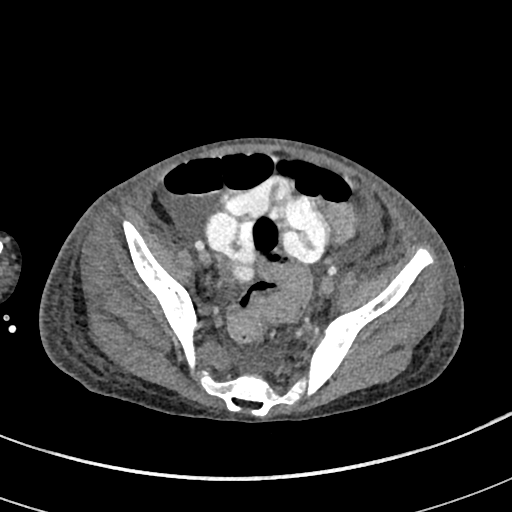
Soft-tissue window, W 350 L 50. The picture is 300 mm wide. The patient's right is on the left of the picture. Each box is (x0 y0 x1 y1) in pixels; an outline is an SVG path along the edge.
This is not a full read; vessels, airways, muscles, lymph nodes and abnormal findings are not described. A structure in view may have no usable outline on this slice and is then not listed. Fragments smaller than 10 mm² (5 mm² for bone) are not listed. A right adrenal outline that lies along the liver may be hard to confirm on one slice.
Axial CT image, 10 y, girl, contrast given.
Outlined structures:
[{"structure": "large intestine", "location": ["outline M243 152H262L269 154L273 159L271 176L252 189H228L206 196H180L168 192L162 185L164 173L175 164L192 158Z", "outline M261 215L269 217L277 225L281 248L307 265L312 274L309 302L302 318L296 324H282L270 328L256 308L237 304L238 297L255 276L256 253L252 229L254 222Z", "outline M280 157L314 162L335 171L350 183L353 190L350 200L355 222V234L351 239L335 247L332 246V227L319 207L310 196L298 193L289 178L276 171V161Z"]},
{"structure": "small intestine", "location": ["outline M274 175L290 180L297 194L311 199L331 229L329 243L318 261L305 262L282 247L280 228L275 220L267 214H260L253 221L250 232L255 258L254 274L245 283L234 277L231 260L208 245L206 227L210 217L222 208V192L250 191Z"]},
{"structure": "gonad (ovary)", "location": ["(218 257 232 276)"]},
{"structure": "rectum", "location": ["(226 306 265 344)"]},
{"structure": "bones", "location": ["outline M124 222H129L135 228L154 259L187 292L191 300L196 324L192 333L194 353L192 366L179 338L165 316L159 300L135 268L124 231Z", "outline M203 370L208 373L215 383L220 384L231 382L244 376L259 379L265 382L279 397L285 396L296 383L304 382V384L298 397L292 403H276L271 406L264 415H256L252 411L261 408L263 405L262 401L233 396L230 399L239 409L235 411L229 409L223 398L211 394L206 390L200 380V374Z", "outline M420 249H424L432 261L419 271L395 304L358 331L346 354L330 376L316 390L308 393L312 357L325 337L328 326L338 317L360 308L378 296Z"]},
{"structure": "skin surface", "location": ["(0 232 21 301)", "outline M253 137L311 144L360 164L401 193L439 234L457 271L464 317L459 345L433 381L377 405L330 417L239 423L171 415L96 393L65 373L48 356L38 321L42 292L60 248L85 211L105 192L154 164L209 144Z"]}]